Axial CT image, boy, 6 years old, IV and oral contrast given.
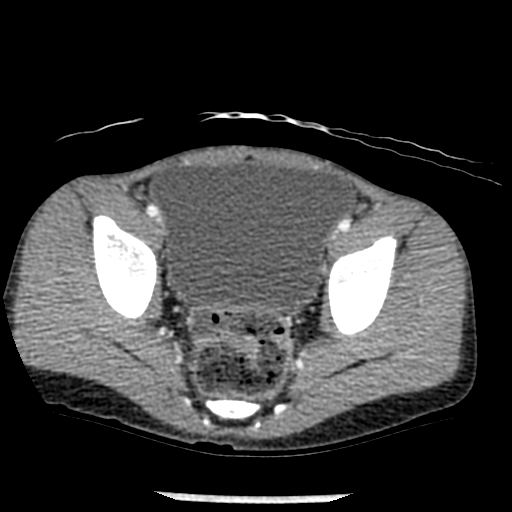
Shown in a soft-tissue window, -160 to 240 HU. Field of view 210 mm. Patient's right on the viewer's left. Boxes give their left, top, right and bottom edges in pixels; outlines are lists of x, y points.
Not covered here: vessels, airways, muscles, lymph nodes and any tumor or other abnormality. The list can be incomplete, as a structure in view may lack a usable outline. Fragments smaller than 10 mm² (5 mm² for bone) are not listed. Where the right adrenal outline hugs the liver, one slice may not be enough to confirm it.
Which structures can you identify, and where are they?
Large intestine: outline (206, 308) (274, 312) (285, 319) (288, 333) (281, 337) (266, 335) (253, 339) (217, 337) (201, 343) (194, 343) (187, 332) (188, 314) (191, 310). Urinary bladder at outline (248, 160) (298, 164) (333, 172) (351, 185) (353, 207) (329, 231) (317, 283) (311, 296) (300, 306) (276, 310) (185, 303) (177, 296) (169, 278) (167, 232) (151, 196) (152, 177) (159, 170) (171, 166). Rectum: outline (261, 338) (282, 341) (289, 348) (285, 380) (276, 394) (265, 399) (236, 399) (209, 396) (198, 390) (192, 375) (192, 359) (198, 347) (222, 339) (251, 343). The bones are at outline (101, 215) (110, 218) (121, 230) (143, 242) (154, 255) (156, 277) (152, 294) (143, 312) (135, 318) (126, 317) (116, 311) (108, 303) (99, 283) (94, 257) (93, 224) (94, 219); outline (218, 400) (244, 401) (247, 403) (256, 404) (258, 408) (251, 414) (243, 417) (224, 417) (214, 412) (206, 404) (208, 401) (214, 402); left=275, top=405, right=284, bottom=413; outline (388, 236) (395, 240) (395, 248) (382, 306) (373, 321) (362, 330) (352, 334) (342, 333) (333, 320) (329, 304) (328, 286) (331, 270) (341, 257) (368, 248) (377, 240). The skin surface is at outline (211, 144) (270, 145) (313, 153) (385, 188) (419, 200) (444, 219) (464, 250) (474, 295) (477, 363) (471, 386) (461, 399) (436, 413) (353, 440) (303, 450) (252, 452) (159, 437) (66, 409) (43, 395) (21, 357) (1, 304) (1, 287) (31, 216) (49, 195) (73, 179) (128, 170) (182, 150).